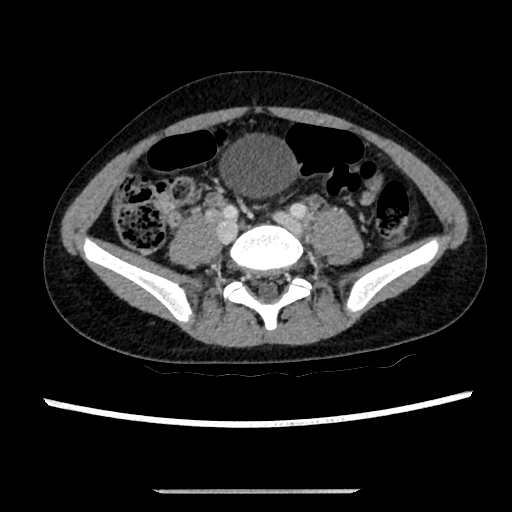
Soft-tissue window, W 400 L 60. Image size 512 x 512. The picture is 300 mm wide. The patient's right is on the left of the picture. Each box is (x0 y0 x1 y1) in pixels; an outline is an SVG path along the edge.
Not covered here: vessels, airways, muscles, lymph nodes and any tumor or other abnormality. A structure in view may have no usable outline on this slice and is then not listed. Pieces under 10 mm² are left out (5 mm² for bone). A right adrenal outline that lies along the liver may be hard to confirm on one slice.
Axial CT image, 9-year-old male, IV contrast given.
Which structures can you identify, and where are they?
The small bowel is at outline M164 177L172 178L168 189V197L181 216L180 223L172 231L168 228L166 224L164 210L154 192L153 187V183L155 180Z; outline M342 163L349 165L358 164V174L365 180L372 178L379 172L382 173L383 183L371 204H360L355 197L356 193L354 191L350 192L342 190L337 195L332 197L326 195L323 188L324 179L336 165Z. Large bowel: outline M134 171L142 172L149 177L151 188L165 220V243L150 254L139 253L126 247L118 238L111 219L112 196L122 178Z; outline M217 125L225 126L229 130V137L220 152L211 161L195 167L170 172L155 171L145 164L144 154L155 141L165 136Z; outline M178 174L190 176L199 187L201 193V196L198 200L180 207H178L172 202L169 195L171 184Z; outline M294 121L355 132L365 142V153L354 164L341 162L336 164L328 173L310 178L301 177L297 172L296 156L283 137L285 130Z; outline M365 159L373 160L378 168L377 173L369 178H364L359 173L360 164Z; outline M391 179L402 181L407 188L409 197V219L404 233L399 238L393 241H384L376 232L374 224V207L380 191Z. The bladder is at outline M249 134H267L280 139L290 149L295 160V174L291 183L270 197L253 199L242 196L230 189L220 176L218 166L225 149L238 138Z. Bone at outline M87 239L122 261L177 284L183 290L191 311L188 319L186 321L179 320L154 295L140 285L88 259L84 251V244Z; outline M296 278L303 279L311 285L309 294L282 306L277 311L276 326L273 329L266 328L262 316L256 310L245 304L231 301L227 297H224L223 294L224 289L229 284L237 281L241 283L246 291L255 300L261 304L270 305L277 303L281 299L282 296L287 292L292 281Z; outline M260 226H277L289 232L302 247L299 257L293 263L286 266L264 270L240 265L231 255L232 247L243 234Z; outline M432 240H435L437 243V250L430 260L413 267L390 280L360 309L353 311L348 307L347 303L352 289L360 278L387 263L411 253Z. Body surface (skin) at outline M241 70L285 72L332 86L408 133L453 172L475 206L487 250L481 287L469 307L454 322L409 343L340 358L272 365L162 364L98 345L81 335L61 316L46 288L43 255L52 215L70 181L122 128L166 94L206 76Z.